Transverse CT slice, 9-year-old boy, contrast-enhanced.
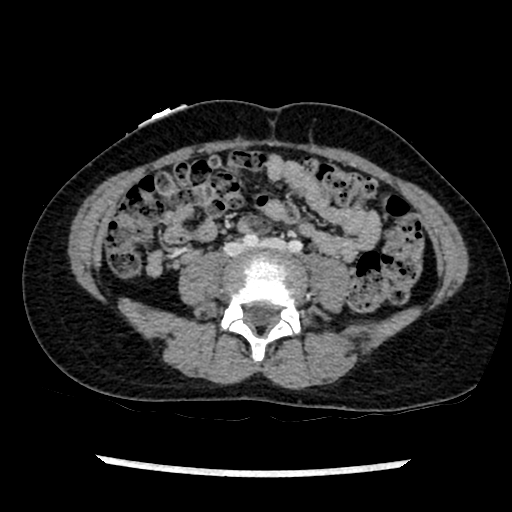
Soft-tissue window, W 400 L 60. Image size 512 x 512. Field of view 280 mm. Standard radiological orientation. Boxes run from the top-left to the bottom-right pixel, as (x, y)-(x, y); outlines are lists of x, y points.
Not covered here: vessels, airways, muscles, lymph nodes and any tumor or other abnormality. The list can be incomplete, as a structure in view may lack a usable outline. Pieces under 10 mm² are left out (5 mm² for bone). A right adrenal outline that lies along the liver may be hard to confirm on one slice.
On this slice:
- Small intestine: outline (230, 148) (266, 150) (278, 153) (285, 161) (296, 160) (318, 181) (336, 206) (354, 210) (376, 209) (382, 223) (377, 244) (359, 252) (350, 263) (346, 263) (312, 250) (292, 228) (261, 235) (236, 231) (239, 217) (253, 208) (256, 193) (269, 191) (295, 204) (303, 217) (320, 230) (342, 235) (336, 224) (325, 221) (312, 211) (283, 183) (268, 179) (262, 171) (244, 169) (239, 173) (246, 205) (223, 213) (215, 223) (218, 233) (210, 241) (168, 243) (163, 239) (159, 225) (150, 239) (143, 229) (112, 217) (121, 196) (144, 174)
- Large intestine: outline (111, 219) (125, 226) (141, 230) (146, 236) (146, 239) (137, 245) (141, 256) (142, 270) (134, 277) (118, 277) (108, 265) (104, 247) (104, 230); outline (303, 154) (313, 154) (346, 170) (370, 174) (417, 211) (425, 233) (423, 264) (405, 302) (398, 305) (383, 303) (367, 314) (358, 314) (349, 308) (346, 294) (354, 262) (362, 252) (381, 247) (384, 231) (393, 219) (379, 205) (354, 208) (336, 204) (299, 159)
- Skeleton: outline (254, 262) (274, 264) (282, 268) (284, 272) (282, 281) (293, 301) (299, 320) (297, 331) (269, 341) (265, 345) (263, 356) (258, 360) (253, 357) (252, 346) (244, 336) (222, 325) (224, 313) (233, 296) (245, 285) (245, 271) with a hole (257, 299) (266, 299) (284, 308) (281, 319) (266, 338) (256, 337) (241, 320) (241, 305)
- Outer skin contour: outline (210, 100) (239, 100) (266, 106) (320, 102) (356, 110) (378, 120) (405, 139) (469, 202) (489, 227) (510, 267) (510, 298) (491, 354) (472, 388) (459, 397) (431, 407) (378, 414) (308, 409) (262, 401) (131, 401) (89, 389) (71, 379) (52, 362) (32, 331) (22, 292) (26, 249) (43, 210) (76, 172) (148, 118) (173, 106)